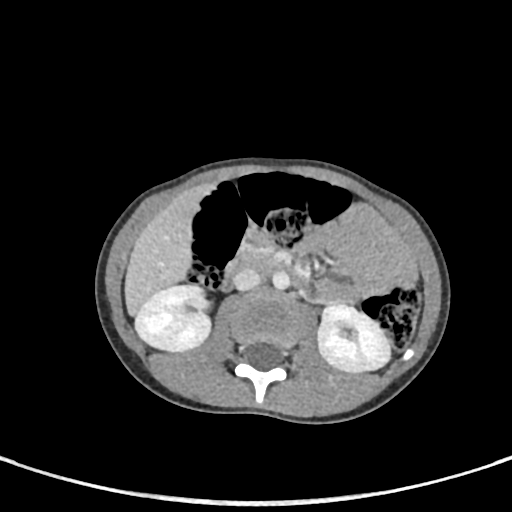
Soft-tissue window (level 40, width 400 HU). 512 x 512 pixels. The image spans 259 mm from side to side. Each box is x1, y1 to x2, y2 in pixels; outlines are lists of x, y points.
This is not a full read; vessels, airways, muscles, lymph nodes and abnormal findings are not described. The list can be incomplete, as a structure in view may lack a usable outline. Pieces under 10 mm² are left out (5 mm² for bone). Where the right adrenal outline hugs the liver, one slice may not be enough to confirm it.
Axial CT, girl aged 5, with contrast.
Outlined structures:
- Spinal canal: x1=246 y1=340 x2=283 y2=370
- Liver: outline [206, 182, 216, 184, 197, 200, 191, 212, 188, 223, 189, 261, 183, 277, 178, 282, 154, 290, 131, 316, 124, 298, 124, 279, 136, 238, 175, 196, 196, 184]
- Duodenum: outline [248, 253, 270, 258, 285, 264, 305, 280, 305, 285, 300, 289, 294, 288, 290, 283, 288, 274, 283, 270, 277, 269, 269, 275, 264, 276, 252, 267, 246, 267, 237, 271, 234, 274, 232, 278, 234, 288, 229, 292, 224, 292, 221, 287, 230, 263, 237, 257]
- Small intestine: x1=241 y1=235 x2=275 y2=256; outline [357, 202, 369, 204, 406, 242, 417, 263, 418, 281, 366, 293, 355, 304, 319, 302, 313, 295, 312, 281, 335, 262, 328, 256, 298, 255, 293, 250, 312, 232, 341, 216]
- Large intestine: outline [266, 170, 294, 172, 334, 182, 353, 192, 353, 202, 289, 250, 275, 246, 261, 234, 251, 235, 229, 261, 216, 291, 198, 283, 184, 283, 191, 262, 190, 223, 200, 199, 222, 180]; outline [408, 284, 412, 284, 418, 290, 421, 297, 421, 310, 417, 326, 407, 349, 402, 353, 398, 353, 395, 351, 390, 338, 383, 328, 362, 311, 358, 303, 361, 298, 368, 294, 381, 294, 391, 288]
- Right kidney: outline [188, 284, 200, 286, 207, 293, 204, 299, 192, 299, 186, 303, 189, 310, 203, 312, 209, 317, 211, 330, 205, 341, 195, 348, 181, 352, 161, 350, 143, 341, 134, 326, 134, 318, 140, 307, 162, 288]
- Left kidney: outline [331, 304, 345, 304, 357, 309, 382, 330, 391, 347, 391, 357, 385, 365, 375, 370, 348, 373, 324, 360, 318, 351, 317, 332, 322, 312]
- Bones: outline [240, 364, 246, 364, 261, 372, 266, 372, 275, 368, 280, 368, 285, 373, 285, 376, 282, 379, 271, 381, 266, 386, 262, 399, 258, 401, 256, 399, 256, 390, 253, 382, 248, 377, 238, 375, 236, 373, 236, 368]; x1=404 y1=350 x2=411 y2=358
- Skin surface: outline [242, 158, 312, 160, 344, 168, 405, 200, 433, 233, 449, 278, 449, 311, 445, 329, 422, 370, 398, 394, 376, 409, 335, 423, 296, 423, 262, 415, 197, 411, 167, 401, 142, 385, 110, 345, 96, 306, 95, 277, 102, 246, 116, 220, 134, 199, 162, 182, 205, 164]